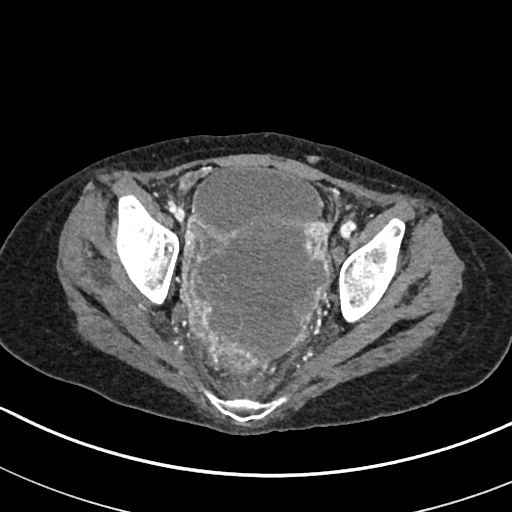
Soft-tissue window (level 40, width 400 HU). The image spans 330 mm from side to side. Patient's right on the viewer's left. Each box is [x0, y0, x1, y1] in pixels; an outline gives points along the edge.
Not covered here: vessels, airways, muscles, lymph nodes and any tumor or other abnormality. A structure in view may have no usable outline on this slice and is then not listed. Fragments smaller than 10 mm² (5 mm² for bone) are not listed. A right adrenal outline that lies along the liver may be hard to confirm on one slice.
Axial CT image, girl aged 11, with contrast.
On this slice:
Urinary bladder: outline 232,168 270,169 305,182 319,196 318,213 299,222 265,217 232,235 216,233 197,216 194,199 200,185 211,174
Rectum: [220, 355, 255, 374]
Uterus and cervix: outline 192,216 221,237 231,237 265,219 294,224 323,220 333,225 325,243 330,284 321,293 297,341 269,363 257,366 249,355 219,354 199,342 186,308 181,275 188,223
Gonad (ovary): [171, 303, 186, 322]
Skeleton: outline 128,195 132,195 155,221 173,233 178,240 178,252 168,290 161,303 152,301 130,279 117,250 119,201; outline 208,394 224,402 234,400 249,400 256,402 260,405 270,405 281,398 285,399 262,417 239,421 230,415 222,412 212,402 207,395; outline 394,218 404,225 395,271 377,302 361,317 348,321 342,314 340,305 340,270 355,251 368,243
Outer skin contour: outline 252,132 286,134 334,146 401,172 434,189 510,248 511,346 510,352 489,377 468,391 397,415 347,425 231,437 117,405 90,391 48,377 1,348 1,242 42,195 83,168 126,150 185,136